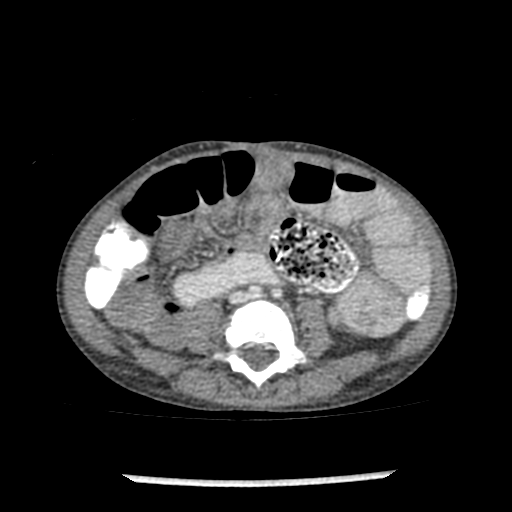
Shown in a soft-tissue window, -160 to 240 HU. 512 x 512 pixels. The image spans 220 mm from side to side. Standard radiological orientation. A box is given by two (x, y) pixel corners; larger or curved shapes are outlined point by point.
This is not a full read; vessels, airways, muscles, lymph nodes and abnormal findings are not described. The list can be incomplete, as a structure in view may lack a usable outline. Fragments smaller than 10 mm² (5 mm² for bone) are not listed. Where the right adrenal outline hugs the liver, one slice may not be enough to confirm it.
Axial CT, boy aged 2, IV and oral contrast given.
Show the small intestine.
Outline (229, 148) (262, 149) (279, 154) (288, 166) (284, 196) (301, 208) (326, 206) (343, 194) (363, 196) (381, 188) (399, 203) (425, 243) (431, 272) (429, 283) (418, 285) (403, 298) (405, 323) (399, 330) (388, 336) (340, 331) (332, 325) (322, 301) (260, 282) (239, 285) (226, 297) (201, 299) (193, 309) (185, 346) (178, 352) (148, 345) (136, 335) (120, 331) (108, 322) (103, 311) (123, 274) (138, 269) (149, 255) (146, 239) (119, 218) (126, 198) (146, 175) (160, 167) with a hole (291, 212) (302, 213) (340, 231) (355, 250) (362, 269) (341, 294) (327, 296) (309, 287) (292, 288) (283, 283) (265, 262) (261, 250) (265, 235) (280, 217).
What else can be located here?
Large intestine: outline (115, 221) (145, 241) (147, 254) (146, 258) (135, 269) (125, 269) (121, 273) (117, 286) (106, 304) (102, 308) (96, 309) (89, 303) (84, 292) (84, 277) (88, 266) (96, 260) (93, 249) (100, 233) (106, 226); outline (291, 214) (330, 228) (347, 241) (357, 257) (359, 270) (342, 291) (329, 294) (310, 286) (290, 285) (268, 262) (264, 250) (266, 238) (281, 219); outline (295, 159) (308, 160) (363, 174) (375, 178) (380, 182) (380, 185) (370, 193) (349, 194) (341, 192) (328, 203) (300, 206) (288, 199) (286, 194) (292, 162); outline (424, 285) (428, 285) (430, 287) (429, 301) (423, 313) (418, 318) (409, 319) (406, 316) (405, 312) (406, 298) (415, 289)
Bones: outline (258, 300) (269, 302) (284, 313) (291, 327) (294, 345) (304, 358) (304, 361) (288, 367) (283, 372) (274, 372) (258, 386) (244, 373) (233, 370) (227, 360) (214, 358) (217, 353) (227, 355) (234, 349) (226, 339) (225, 333) (234, 313) (239, 308) with a hole (247, 341) (273, 342) (280, 356) (264, 370) (255, 372) (236, 355) (235, 348)
Skin surface: outline (276, 140) (311, 144) (344, 154) (391, 178) (425, 207) (447, 243) (457, 282) (453, 315) (439, 344) (408, 377) (384, 393) (346, 407) (307, 413) (196, 411) (155, 401) (107, 377) (76, 346) (58, 309) (58, 268) (78, 223) (113, 188) (173, 150) (192, 144) (238, 148)